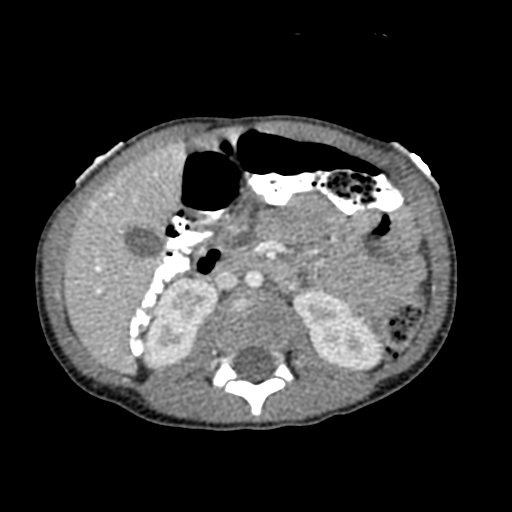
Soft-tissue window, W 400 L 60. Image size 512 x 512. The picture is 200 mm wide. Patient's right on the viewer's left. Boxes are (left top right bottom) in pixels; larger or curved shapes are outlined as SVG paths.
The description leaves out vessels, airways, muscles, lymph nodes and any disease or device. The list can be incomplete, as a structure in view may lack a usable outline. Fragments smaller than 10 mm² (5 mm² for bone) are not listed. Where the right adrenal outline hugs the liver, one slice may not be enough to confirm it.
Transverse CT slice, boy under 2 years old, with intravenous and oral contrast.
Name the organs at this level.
Vertebral canal, liver, gallbladder, duodenum, small bowel, large bowel, right kidney and left kidney.
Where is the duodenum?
Outline M209 240H215L228 249L258 257L264 261L281 260L287 263L299 274L302 280L301 289L291 298H288L280 292L272 279L258 270L246 272L240 277L231 271L220 270L209 280H204L192 274L189 270L192 255L202 244Z.
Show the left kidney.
Outline M310 291L324 292L339 299L353 314L363 320L383 347L381 357L374 366L369 369H354L328 361L317 353L311 340L310 328L293 304L296 295Z.
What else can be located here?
- Vertebral canal: (234 347 273 381)
- Liver: outline M238 126L245 127L190 149L183 155L177 204L167 214L160 230L129 223L121 231L120 241L128 253L159 262L151 271L145 291L127 322V348L136 374L122 373L103 365L78 339L64 295L66 261L80 213L102 185L138 158L209 130Z
- Gallbladder: (122 227 164 255)
- Small bowel: outline M248 188L262 196L265 204L272 208H284L298 194L318 192L348 219L361 210L392 214L407 206L421 234L418 253L424 256L427 269L423 282L425 302L401 295L386 297L377 312L373 330L365 317L353 311L343 298L323 289H305L303 274L291 261L297 247L267 238L240 249L216 239L214 236L221 220L242 202Z
- Large bowel: outline M251 126L296 140L333 144L371 160L395 178L405 201L393 211L361 207L348 215L318 188L301 189L284 204L271 205L263 193H257L249 185L241 199L220 216L213 234L193 248L188 269L174 275L157 297L144 335L143 352L136 357L130 348V322L162 259L166 247L162 231L172 212L180 205L186 154Z; (377 298 423 361)
- Right kidney: outline M182 278L199 280L213 287L217 292L215 307L198 328L187 355L164 366L150 367L145 360V344L150 325L157 317L156 306L166 290Z
- Bone: outline M224 359H227L229 366L235 373L236 376L233 379L235 381H247L254 385L261 384L269 379L275 378L277 376L275 372L281 364L286 367L292 378L288 381L284 379V385L282 388L266 396L261 405L260 412L256 415L252 413L251 406L244 397L227 392L224 384L222 386L214 384V377L221 367L223 363L222 360Z
- Body surface (skin): outline M276 116L317 119L394 142L413 152L429 169L445 207L457 264L454 314L437 354L410 382L378 401L323 421L284 428L204 430L168 426L143 419L84 390L70 378L53 355L37 309L36 252L42 230L54 208L98 156L152 126L188 117L252 119Z